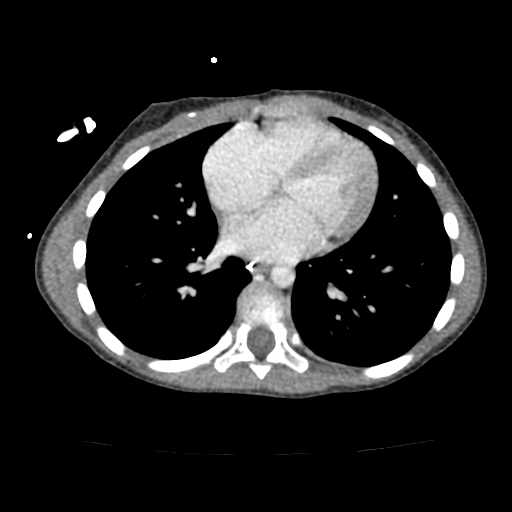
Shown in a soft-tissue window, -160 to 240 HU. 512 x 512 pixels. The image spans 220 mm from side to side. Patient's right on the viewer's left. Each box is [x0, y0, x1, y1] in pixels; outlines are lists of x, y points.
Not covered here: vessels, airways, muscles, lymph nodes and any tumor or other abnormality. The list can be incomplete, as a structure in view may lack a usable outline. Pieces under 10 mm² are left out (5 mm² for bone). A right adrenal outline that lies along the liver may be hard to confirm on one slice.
Axial CT, 4 y, female, with intravenous and oral contrast.
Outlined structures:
| Structure | Location |
|---|---|
| Right lung | outline 220,125 226,127 206,142 207,148 199,168 207,203 215,219 215,237 204,256 200,253 181,267 189,275 205,276 221,270 225,262 235,258 241,261 250,279 235,296 233,316 212,345 198,353 171,359 144,353 126,344 107,325 96,306 86,269 90,229 106,197 141,160 192,134 with a hole 194,196 198,202 198,215 189,218 184,208 with a hole 184,282 196,287 198,296 181,302 174,288 |
| Heart | outline 278,118 322,119 364,143 371,150 377,169 377,188 371,209 360,228 346,242 324,253 283,261 230,254 218,239 216,219 202,172 204,157 233,126 245,121 |
| Esophagus | [246, 260, 271, 272] |
| Spinal canal | [247, 327, 274, 355] |
| Left lung | outline 332,118 346,120 367,130 407,157 439,204 452,249 449,291 428,332 402,355 366,367 339,364 316,355 304,344 290,316 289,296 297,264 331,250 350,236 365,219 376,192 377,172 371,152 361,141 338,128 |
| Bones | [73, 241, 85, 268]; [77, 284, 94, 313]; [86, 191, 104, 216]; [98, 328, 123, 354]; [123, 147, 149, 168]; outline 228,331 231,334 230,343 207,362 201,363 194,367 179,372 159,371 153,369 149,365 155,361 180,360 201,354 215,346; outline 248,321 250,328 246,336 246,346 253,355 253,359 246,361 235,361 231,363 224,371 219,371 214,366 216,360 233,347 236,342 236,334 238,329 242,324 246,324; [250, 364, 270, 378]; outline 265,296 269,302 275,303 275,309 281,313 277,320 286,330 285,340 288,346 307,362 307,367 301,372 286,363 270,362 267,360 267,356 273,350 276,344 274,333 266,322 263,320 254,319 251,316 252,311 257,310 261,305 258,302 260,302; [293, 336, 298, 343]; [365, 355, 411, 377]; [369, 126, 393, 143]; [417, 164, 435, 186]; [434, 299, 454, 329]; [444, 213, 458, 238]; [451, 254, 464, 283] |
| Skin surface | outline 279,89 332,91 365,100 399,119 429,145 463,196 481,235 486,283 473,319 447,347 399,379 371,389 313,397 181,391 150,383 109,363 59,321 40,293 35,258 46,226 109,145 147,108 179,98 237,96 |